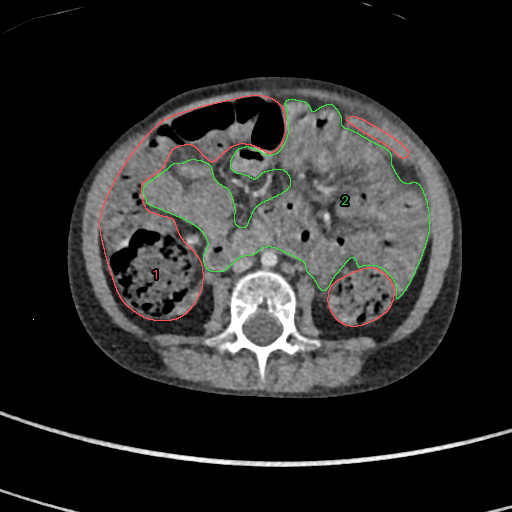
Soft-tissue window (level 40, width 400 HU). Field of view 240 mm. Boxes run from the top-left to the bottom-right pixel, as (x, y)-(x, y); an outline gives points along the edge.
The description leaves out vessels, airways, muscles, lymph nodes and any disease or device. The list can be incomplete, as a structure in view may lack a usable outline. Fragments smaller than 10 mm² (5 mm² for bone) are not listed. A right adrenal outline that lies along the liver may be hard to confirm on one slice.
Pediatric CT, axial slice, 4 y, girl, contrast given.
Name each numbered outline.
1: large intestine
2: small intestine
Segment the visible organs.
| Label | Position |
|---|---|
| Large intestine | outline (249, 95) (267, 96) (283, 108) (285, 135) (276, 150) (268, 153) (240, 143) (211, 162) (194, 146) (180, 145) (171, 151) (163, 167) (141, 186) (145, 207) (174, 220) (180, 236) (198, 256) (203, 272) (199, 295) (185, 314) (171, 320) (143, 317) (122, 301) (108, 267) (99, 228) (106, 196) (131, 153) (158, 123) (180, 112); outline (367, 267) (380, 270) (390, 279) (394, 289) (393, 300) (387, 311) (376, 319) (357, 326) (345, 325) (338, 321) (330, 311) (327, 301) (328, 291) (330, 286) (338, 279); outline (350, 116) (356, 116) (361, 118) (395, 138) (407, 149) (407, 156) (401, 158) (386, 145) (349, 123) (346, 120) (346, 118); about 46.1 cm² on this slice |
| Small intestine | outline (288, 99) (304, 101) (312, 111) (332, 104) (345, 128) (387, 149) (399, 178) (405, 183) (416, 182) (422, 188) (429, 211) (429, 232) (415, 272) (398, 298) (393, 279) (383, 269) (376, 265) (358, 267) (353, 257) (325, 290) (318, 287) (301, 260) (270, 246) (252, 255) (241, 256) (223, 271) (210, 271) (203, 262) (208, 244) (204, 234) (185, 219) (146, 202) (143, 187) (147, 182) (173, 163) (201, 160) (211, 166) (214, 178) (231, 193) (234, 221) (244, 227) (253, 209) (284, 191) (290, 185) (290, 178) (282, 169) (273, 169) (253, 179) (234, 172) (230, 168) (230, 160) (238, 148) (245, 146) (267, 155) (281, 148) (288, 133) (284, 104); about 62.8 cm² on this slice |
| Skeleton | outline (258, 272) (277, 274) (290, 287) (295, 302) (293, 313) (295, 330) (303, 338) (319, 343) (309, 351) (303, 348) (292, 353) (280, 348) (272, 350) (265, 359) (263, 374) (260, 371) (257, 354) (253, 350) (241, 347) (234, 352) (229, 349) (221, 352) (215, 345) (205, 343) (207, 339) (227, 331) (232, 318) (231, 302) (236, 285) (244, 277) with a hole (256, 309) (275, 314) (284, 327) (282, 334) (265, 347) (254, 345) (241, 331) (244, 320) |
| Outer skin contour | outline (266, 76) (326, 80) (375, 99) (406, 122) (425, 142) (444, 168) (455, 191) (461, 218) (462, 258) (459, 291) (451, 321) (438, 346) (421, 365) (378, 389) (350, 396) (303, 399) (227, 395) (169, 385) (136, 374) (106, 355) (86, 331) (74, 305) (67, 261) (70, 219) (80, 187) (102, 152) (122, 132) (175, 96) (197, 88) |